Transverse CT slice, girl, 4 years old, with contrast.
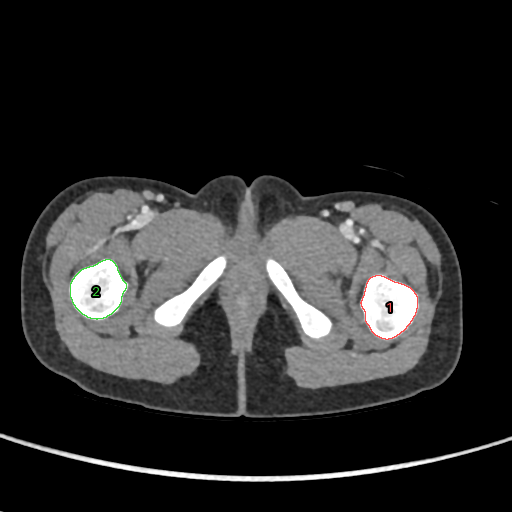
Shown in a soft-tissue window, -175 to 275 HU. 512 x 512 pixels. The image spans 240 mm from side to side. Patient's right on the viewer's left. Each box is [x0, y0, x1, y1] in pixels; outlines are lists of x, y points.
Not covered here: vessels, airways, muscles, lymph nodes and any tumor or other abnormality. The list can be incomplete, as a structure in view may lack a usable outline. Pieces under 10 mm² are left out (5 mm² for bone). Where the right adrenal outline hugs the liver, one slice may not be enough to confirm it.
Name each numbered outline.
1: upper left femur
2: upper right femur
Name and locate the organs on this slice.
- Upper right femur: outline 105,259 110,259 115,263 122,279 126,283 126,288 122,294 119,306 111,314 103,318 90,318 82,314 73,304 70,297 70,283 81,269
- Rectum: [235, 292, 251, 308]
- Upper left femur: outline 375,275 381,275 404,284 410,287 417,296 416,312 410,323 399,334 388,339 381,338 371,331 365,321 365,312 360,303 368,279
- Remaining bones: outline 221,256 225,259 225,266 222,272 191,304 180,322 173,326 165,326 158,323 154,318 155,311 168,300 187,290 201,272 212,261; outline 268,260 273,260 278,263 287,274 298,296 303,301 321,312 330,321 330,329 325,335 315,338 311,337 304,331 293,307 269,276 266,267
- Body surface (skin): outline 105,176 148,178 186,189 224,176 269,176 311,194 367,191 397,196 417,204 443,228 459,264 463,328 461,349 453,370 435,387 395,405 347,415 286,421 166,415 107,399 78,387 47,368 26,339 20,308 21,266 30,232 46,206 71,185